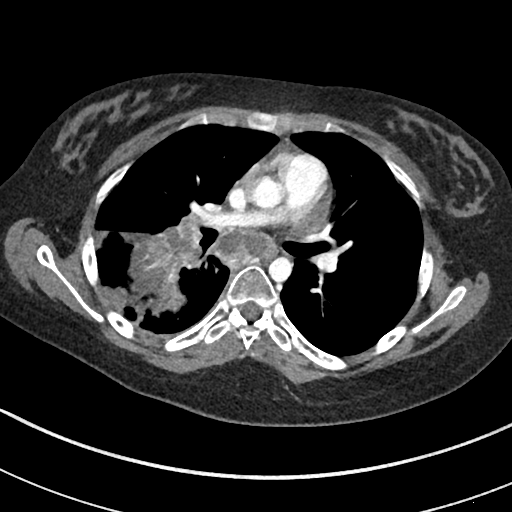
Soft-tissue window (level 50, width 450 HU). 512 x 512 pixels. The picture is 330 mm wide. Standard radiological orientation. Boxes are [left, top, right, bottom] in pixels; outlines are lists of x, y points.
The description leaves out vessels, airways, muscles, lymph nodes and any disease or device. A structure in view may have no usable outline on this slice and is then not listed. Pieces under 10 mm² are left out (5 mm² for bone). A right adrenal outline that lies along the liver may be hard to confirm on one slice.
Pediatric CT, axial slice, girl aged 11, contrast given.
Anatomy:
Right breast at outline 172,75 210,78 220,82 225,89 209,104 173,113 136,131 78,183 63,183 45,172 42,162 44,142 70,108 121,83. Right lung: outline 210,124 266,132 277,140 233,182 221,202 200,203 192,199 187,204 188,212 175,224 154,233 118,231 122,242 130,246 125,276 116,285 103,282 98,269 98,251 110,241 113,231 96,226 103,202 132,166 155,146 182,130; [129, 310, 133, 316]; outline 211,256 216,258 229,272 223,288 207,311 194,323 178,331 157,333 143,326 142,324 148,316 159,318 165,312 175,316 179,314 188,304 188,297 180,285 180,273 183,269 201,271 203,268 206,270 208,268 208,258; [203, 229, 216, 244]. Heart: outline 279,152 300,152 314,157 323,165 329,178 331,207 322,230 311,241 300,242 284,229 242,225 228,213 228,196 235,184 255,164. The spinal canal is at [241, 302, 259, 320]. Esophagus at [264, 246, 277, 259]. Left lung: outline 303,132 343,134 375,153 414,202 421,221 423,241 413,302 402,318 373,345 350,355 334,355 311,343 290,320 280,298 294,267 294,256 284,247 286,242 329,244 326,251 309,258 319,278 319,285 310,289 315,294 322,292 324,276 336,270 339,257 353,243 348,240 338,244 330,234 334,224 330,218 335,206 335,189 326,165 292,140 294,134. Left breast at outline 376,101 406,102 424,108 460,129 489,154 501,171 506,189 503,212 493,230 475,234 452,224 443,213 436,189 422,165 402,147 356,119 354,113 358,106. The bones are at outline 42,245 46,245 49,248 58,271 77,292 84,303 103,318 101,321 93,317 83,307 65,283 52,269 43,265 38,260 37,251; [82, 238, 97, 283]; outline 125,166 127,166 127,168 121,178 105,193 100,201 97,201 98,193 106,181 117,170 122,169; [108, 312, 132, 337]; outline 250,266 257,266 263,271 277,299 268,307 261,306 253,299 235,305 228,302 225,316 222,315 210,327 212,328 220,322 226,321 234,308 239,311 246,321 245,325 241,324 236,327 230,323 230,328 210,343 206,343 202,338 181,349 168,350 165,346 168,341 198,324 220,302 227,300 228,291 234,278; [182, 113, 207, 127]; outline 278,303 288,320 310,344 319,350 338,358 345,365 339,369 323,367 303,354 292,343 291,348 286,351 273,340 266,328 261,329 258,336 251,342 249,347 246,348 243,339 238,335 240,330 258,330 259,328 256,327 254,323 262,316 264,310 269,310 271,312 273,323 287,335 287,338 290,341 291,340 292,337 290,333 274,316 274,309; [249, 112, 275, 129]; [325, 123, 343, 131]; outline 399,326 405,329 404,334 391,347 385,351 377,353 377,345 380,339 384,335; outline 387,161 393,163 406,174 413,183 415,190 418,193 418,197 416,197 405,184 395,175; outline 459,286 463,286 465,288 465,292 462,298 454,307 451,309 447,309 437,315 418,331 412,331 415,327 423,323 434,314 441,307 451,292; [420, 251, 432, 295]. The skin surface is at outline 168,72 236,74 374,90 430,108 473,136 510,177 510,343 460,387 401,413 345,425 264,428 211,419 132,391 2,319 1,182 20,166 52,122 79,99 118,82.